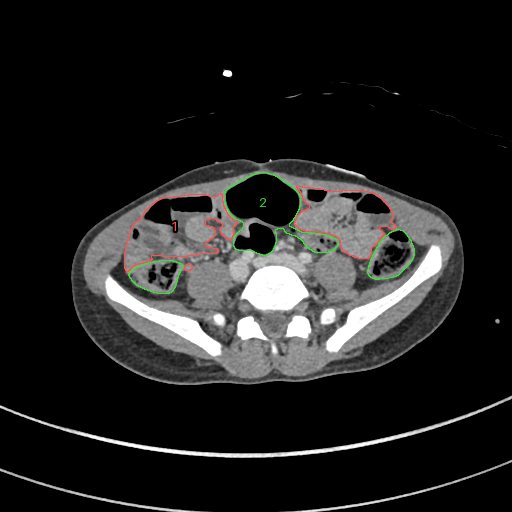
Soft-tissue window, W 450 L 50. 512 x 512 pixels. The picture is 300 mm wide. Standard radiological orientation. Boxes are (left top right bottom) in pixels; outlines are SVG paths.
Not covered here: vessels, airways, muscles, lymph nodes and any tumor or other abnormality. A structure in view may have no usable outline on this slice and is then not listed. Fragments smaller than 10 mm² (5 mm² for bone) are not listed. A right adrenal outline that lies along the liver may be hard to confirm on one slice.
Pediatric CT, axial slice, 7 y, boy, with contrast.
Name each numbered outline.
1: small intestine
2: large intestine
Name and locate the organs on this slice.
The small intestine is at outline M220 193L227 213L237 223L230 240L221 234L220 222L214 218L205 221L206 225L215 230V235L205 245L217 248L216 253L152 255L150 261L136 264L126 272L124 252L131 227L152 203L162 197L188 194L216 196Z; (184 264 192 270); outline M296 186L329 191L373 192L391 209V221L396 227L379 228L384 235L371 248L368 258L349 255L342 250L339 239L334 235L305 231L294 224L297 215L309 207Z. Large intestine at (128 260 183 293); outline M258 172L273 174L298 192L300 206L290 226L302 232L331 236L337 239V246L328 252H314L299 238L278 228L275 230V246L266 255L235 249L233 237L243 223L229 213L224 202V192L236 182Z; (367 229 414 279). Bones at outline M108 277L131 296L147 306L163 312L187 317L197 322L202 331L220 345V353L211 355L202 347L174 331L111 299L106 292L105 286Z; (214 314 223 324); (237 316 266 339); (241 265 308 310); (286 315 310 338); (321 308 335 323); outline M433 245L439 248L441 256V266L434 274L368 322L345 341L337 351H329L326 348V343L329 338L346 323L348 314L353 309L382 298L403 285L419 267Z. Skin surface: outline M290 158L356 172L381 186L427 202L450 218L461 240L463 274L452 308L434 331L395 359L372 369L303 381L253 384L181 385L156 381L122 366L91 339L76 313L71 274L76 250L92 227L130 202L196 168L227 160L263 163Z.